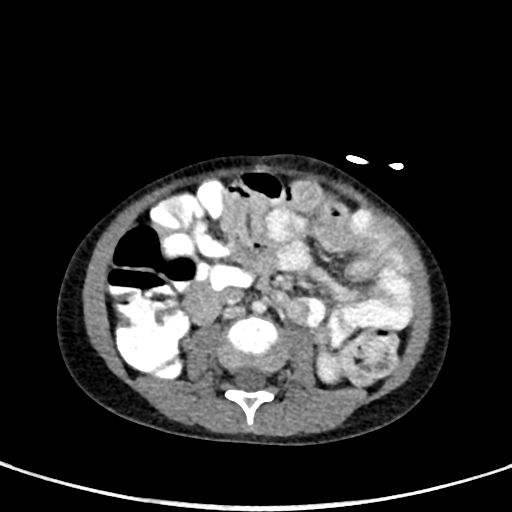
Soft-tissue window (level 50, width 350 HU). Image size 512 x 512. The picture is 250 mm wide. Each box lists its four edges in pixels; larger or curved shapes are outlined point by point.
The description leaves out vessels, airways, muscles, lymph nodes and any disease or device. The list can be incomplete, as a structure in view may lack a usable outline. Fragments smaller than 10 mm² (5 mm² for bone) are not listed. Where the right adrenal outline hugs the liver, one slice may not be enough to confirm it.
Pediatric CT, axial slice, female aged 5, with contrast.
Outlined structures:
The large intestine is at outline (138, 222) (148, 222) (159, 230) (163, 251) (168, 258) (189, 254) (196, 265) (189, 286) (178, 294) (179, 305) (188, 316) (190, 327) (178, 342) (183, 370) (176, 379) (158, 377) (132, 367) (116, 345) (116, 321) (106, 290) (106, 275) (118, 239); outline (369, 327) (390, 329) (398, 335) (399, 341) (395, 352) (399, 362) (389, 375) (376, 380) (365, 388) (360, 388) (342, 374) (341, 363) (336, 354) (355, 335). The small intestine is at outline (246, 171) (272, 172) (289, 182) (313, 180) (337, 194) (352, 212) (366, 210) (372, 214) (395, 238) (409, 260) (413, 284) (413, 312) (409, 323) (399, 330) (380, 325) (360, 327) (337, 351) (317, 350) (311, 330) (289, 320) (285, 310) (265, 293) (254, 287) (228, 286) (222, 292) (224, 302) (216, 319) (210, 324) (196, 324) (182, 301) (197, 274) (197, 260) (189, 252) (166, 254) (162, 231) (152, 221) (150, 211) (168, 196) (184, 191) (195, 193) (207, 179) (220, 180) (228, 185) (236, 175). Left kidney at left=317, top=351, right=340, bottom=384. Bones at outline (229, 390) (240, 390) (244, 392) (264, 391) (270, 393) (272, 395) (272, 398) (269, 401) (262, 402) (256, 408) (253, 414) (253, 419) (250, 422) (248, 421) (242, 407) (237, 402) (227, 397) (226, 393); left=229, top=318, right=276, bottom=352. The skin surface is at outline (274, 153) (307, 155) (348, 171) (399, 211) (430, 247) (445, 279) (451, 324) (445, 359) (429, 390) (407, 413) (379, 429) (316, 445) (258, 445) (183, 437) (135, 423) (101, 406) (82, 390) (68, 371) (56, 327) (60, 287) (68, 264) (84, 236) (126, 196) (182, 166) (231, 154).